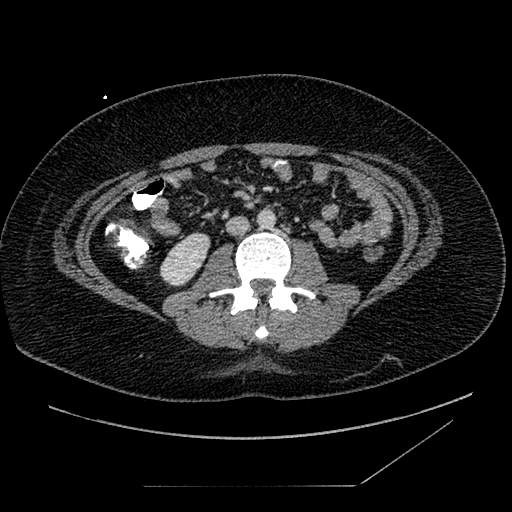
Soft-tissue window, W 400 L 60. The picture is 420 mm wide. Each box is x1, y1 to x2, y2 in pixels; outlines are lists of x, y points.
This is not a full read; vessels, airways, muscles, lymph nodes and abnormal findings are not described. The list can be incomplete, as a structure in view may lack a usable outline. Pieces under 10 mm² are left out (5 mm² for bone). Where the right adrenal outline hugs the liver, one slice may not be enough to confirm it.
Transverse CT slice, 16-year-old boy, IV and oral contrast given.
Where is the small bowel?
Outline [184, 167, 191, 168, 192, 172, 189, 181, 179, 186, 167, 185, 162, 190, 163, 195, 170, 203, 167, 215, 181, 228, 176, 238, 169, 238, 157, 231, 150, 212, 147, 209, 141, 211, 136, 211, 134, 209, 131, 197, 133, 192, 141, 185, 162, 174]; x1=200 y1=161 x2=216 y2=173; outline [262, 157, 286, 159, 291, 167, 291, 176, 289, 179, 284, 183, 270, 168, 262, 167, 259, 161]; outline [313, 163, 328, 163, 351, 168, 374, 178, 383, 189, 390, 205, 391, 229, 389, 233, 370, 243, 346, 250, 326, 247, 308, 224, 308, 222, 320, 219, 322, 209, 326, 205, 335, 203, 339, 206, 338, 211, 328, 222, 338, 234, 364, 221, 370, 206, 355, 193, 348, 177, 342, 172, 332, 174, 326, 187, 317, 185, 310, 172].
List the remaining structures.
Large bowel: x1=103 y1=221 x2=153 y2=271; x1=362 y1=243 x2=387 y2=263
Right kidney: x1=160 y1=233 x2=209 y2=285
Bone: outline [260, 233, 276, 234, 287, 245, 289, 268, 283, 278, 284, 285, 288, 288, 308, 290, 314, 295, 309, 297, 293, 291, 290, 297, 296, 307, 294, 311, 278, 309, 270, 305, 269, 300, 275, 282, 268, 277, 256, 277, 249, 282, 253, 296, 257, 300, 253, 308, 233, 313, 234, 296, 232, 293, 213, 295, 222, 290, 240, 286, 242, 281, 236, 265, 238, 247, 248, 237]; x1=256 y1=327 x2=267 y2=337
Body surface (skin): outline [253, 74, 313, 76, 371, 94, 418, 122, 461, 159, 489, 200, 505, 249, 503, 294, 484, 333, 455, 357, 400, 381, 350, 395, 291, 402, 268, 397, 199, 405, 147, 401, 86, 383, 27, 357, 16, 343, 2, 295, 0, 239, 1, 227, 18, 192, 40, 160, 70, 129, 110, 104, 165, 86]